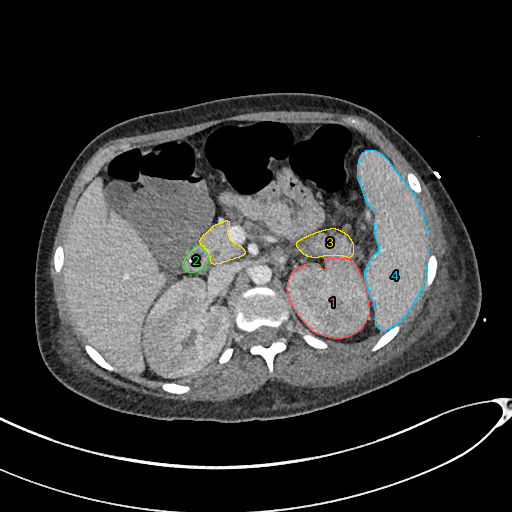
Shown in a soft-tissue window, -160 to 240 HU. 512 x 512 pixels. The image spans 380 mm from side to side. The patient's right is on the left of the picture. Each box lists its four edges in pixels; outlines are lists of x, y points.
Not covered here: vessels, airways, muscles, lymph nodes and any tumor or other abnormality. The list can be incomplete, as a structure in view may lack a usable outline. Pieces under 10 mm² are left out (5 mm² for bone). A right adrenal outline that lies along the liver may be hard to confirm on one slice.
Pediatric CT, axial slice, female aged 15, with contrast.
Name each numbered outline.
1: left kidney
2: duodenum
3: pancreas
4: spleen
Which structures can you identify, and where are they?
- Spinal canal: left=252, top=325, right=275, bottom=346
- Liver: outline (99, 177) (102, 179) (101, 202) (105, 210) (122, 217) (135, 229) (166, 277) (141, 325) (140, 349) (144, 369) (138, 375) (118, 369) (81, 336) (73, 326) (66, 306) (63, 283) (66, 232) (80, 197)
- Gallbladder: left=103, top=180, right=133, bottom=213
- Spleen: outline (365, 150) (382, 154) (411, 189) (427, 232) (428, 253) (423, 286) (407, 313) (385, 331) (375, 324) (375, 308) (364, 278) (366, 265) (378, 251) (374, 234) (375, 214) (367, 204) (357, 178) (358, 159)
- Pancreas: outline (225, 220) (229, 221) (229, 227) (227, 230) (229, 238) (235, 244) (241, 246) (244, 249) (245, 253) (239, 257) (221, 263) (213, 264) (210, 262) (208, 252) (200, 244) (199, 240) (202, 235) (213, 225); left=296, top=228, right=353, bottom=257
- Duodenum: left=182, top=245, right=208, bottom=272
- Small intestine: outline (282, 167) (288, 168) (310, 190) (323, 210) (325, 219) (317, 229) (299, 236) (279, 236) (269, 231) (259, 221) (232, 215) (216, 199) (224, 189) (239, 196) (253, 196) (273, 182) (276, 171)
- Large intestine: outline (178, 138) (189, 140) (195, 148) (198, 168) (213, 200) (215, 215) (184, 255) (180, 268) (166, 271) (127, 217) (135, 199) (132, 186) (122, 179) (107, 177) (105, 166) (112, 156) (124, 150); outline (261, 120) (287, 123) (298, 138) (327, 121) (347, 126) (353, 135) (354, 146) (345, 190) (339, 196) (329, 198) (300, 178) (285, 162) (274, 161) (271, 164) (273, 179) (262, 189) (251, 195) (232, 191) (204, 160) (204, 139) (212, 129) (224, 124)
- Right kidney: outline (184, 278) (200, 278) (205, 282) (202, 312) (206, 313) (214, 305) (223, 306) (229, 312) (230, 326) (221, 351) (212, 361) (195, 373) (167, 378) (153, 370) (144, 355) (143, 329) (150, 310) (162, 294)
- Left kidney: outline (325, 258) (350, 260) (361, 275) (367, 294) (369, 314) (365, 323) (357, 332) (342, 338) (328, 337) (312, 331) (293, 308) (286, 289) (293, 270) (307, 263) (317, 263) (325, 269)
- Skeleton: left=54, top=248, right=63, bottom=270; outline (88, 346) (93, 348) (111, 368) (108, 369) (97, 363) (87, 352) (86, 348); left=163, top=384, right=188, bottom=393; left=220, top=349, right=231, bottom=363; outline (239, 314) (241, 314) (243, 318) (248, 322) (257, 318) (262, 318) (269, 319) (275, 322) (278, 321) (279, 323) (277, 325) (261, 325) (249, 331) (241, 328) (238, 325) (236, 319); left=245, top=288, right=272, bottom=296; outline (276, 342) (282, 342) (285, 345) (285, 347) (273, 357) (273, 364) (270, 369) (265, 359) (260, 354) (252, 353) (250, 350) (254, 346) (268, 348); left=305, top=336, right=325, bottom=348; outline (393, 328) (397, 328) (396, 334) (387, 343) (375, 349) (374, 347) (380, 338); left=408, top=174, right=419, bottom=191; left=428, top=257, right=436, bottom=282
- Outer skin contour: outline (279, 92) (330, 96) (371, 111) (396, 130) (435, 172) (467, 231) (479, 273) (479, 313) (466, 339) (446, 357) (370, 393) (284, 419) (236, 423) (191, 418) (150, 419) (109, 409) (68, 388) (50, 371) (40, 352) (34, 315) (34, 282) (46, 215) (77, 157) (104, 131) (132, 118) (224, 98)